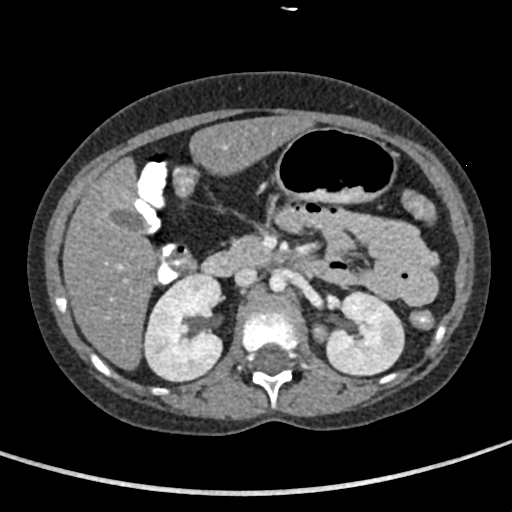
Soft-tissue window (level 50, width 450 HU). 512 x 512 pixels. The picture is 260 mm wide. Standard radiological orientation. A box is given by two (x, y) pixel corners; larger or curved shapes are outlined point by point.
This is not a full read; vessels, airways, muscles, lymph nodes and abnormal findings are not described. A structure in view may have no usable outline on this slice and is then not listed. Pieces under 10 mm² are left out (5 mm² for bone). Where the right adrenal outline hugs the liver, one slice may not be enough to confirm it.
CT, axial slice, female, 5 years old, with contrast.
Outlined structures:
Liver: outline (127, 156) (133, 162) (135, 173) (133, 202) (112, 205) (102, 219) (125, 235) (144, 236) (153, 249) (156, 263) (143, 321) (139, 363) (132, 371) (109, 360) (83, 334) (74, 315) (63, 273) (65, 239) (79, 203) (102, 175); outline (284, 115) (310, 118) (315, 123) (238, 173) (211, 173) (197, 166) (192, 158) (187, 138) (195, 132) (229, 122); 44.1 cm²
Gallbladder: outline (119, 205) (130, 206) (134, 208) (142, 216) (147, 224) (147, 229) (144, 233) (126, 233) (104, 219) (105, 214) (109, 209); 2.3 cm²
Small intestine: outline (153, 152) (166, 152) (168, 155) (167, 175) (162, 190) (165, 207) (155, 213) (161, 222) (160, 228) (155, 233) (146, 235) (149, 225) (142, 214) (134, 206) (134, 202) (138, 180) (144, 167) (143, 160); outline (285, 202) (338, 205) (351, 211) (413, 224) (439, 258) (440, 262) (431, 269) (438, 283) (436, 296) (426, 305) (411, 306) (401, 298) (382, 298) (365, 285) (336, 284) (275, 263) (275, 250) (293, 250) (312, 258) (321, 258) (325, 254) (324, 237) (319, 231) (306, 228) (297, 233) (287, 233) (275, 225) (273, 216) with a hole (346, 229) (375, 258) (372, 269) (357, 270) (343, 259) (347, 251) (356, 249); 31.1 cm²
Right kidney: outline (195, 274) (213, 278) (220, 285) (221, 294) (198, 316) (189, 316) (182, 321) (188, 325) (182, 337) (190, 340) (203, 332) (210, 332) (220, 339) (222, 350) (217, 361) (205, 373) (189, 380) (170, 381) (155, 373) (148, 364) (144, 347) (146, 328) (162, 296) (180, 280); 15.0 cm²
Large intestine: outline (174, 242) (181, 242) (188, 247) (197, 263) (196, 271) (183, 277) (175, 277) (165, 285) (156, 284) (156, 249) (164, 244); outline (181, 164) (187, 164) (192, 166) (198, 172) (198, 177) (193, 188) (193, 193) (188, 198) (185, 199) (177, 197) (174, 194) (173, 190) (173, 172) (174, 169); outline (406, 189) (411, 189) (421, 194) (432, 203) (436, 213) (436, 220) (432, 225) (425, 221) (414, 218) (404, 206) (401, 201) (401, 197); outline (417, 310) (427, 310) (432, 314) (433, 323) (430, 328) (426, 330) (418, 329) (411, 324) (409, 316) (411, 313); 8.6 cm²
Duodenum: outline (219, 252) (239, 268) (228, 276) (217, 276) (204, 273) (201, 270) (202, 263) (208, 257); 1.6 cm²
Pancreas: outline (247, 234) (254, 234) (258, 236) (261, 239) (261, 245) (264, 248) (267, 248) (272, 251) (272, 257) (258, 263) (249, 265) (238, 265) (223, 253) (230, 250) (232, 243) (236, 239); 2.7 cm²
Spinal canal: outline (268, 345) (276, 345) (280, 347) (287, 357) (286, 366) (282, 370) (273, 374) (261, 371) (255, 364) (255, 356) (257, 352)
Stomach: outline (324, 127) (368, 136) (393, 154) (395, 177) (383, 195) (367, 202) (339, 204) (296, 201) (281, 192) (276, 182) (281, 154) (304, 133); 19.5 cm²
Left kidney: outline (353, 292) (380, 299) (393, 311) (402, 325) (402, 349) (394, 363) (378, 373) (356, 375) (338, 370) (328, 360) (326, 342) (324, 340) (320, 343) (312, 335) (315, 322) (325, 325) (329, 332) (339, 328) (348, 335) (359, 332) (358, 325) (349, 320) (341, 309) (343, 300); 12.7 cm²
Bones: (56, 298)-(65, 311); (92, 355)-(109, 374); (153, 388)-(167, 393); outline (269, 312) (281, 315) (283, 319) (291, 326) (292, 335) (296, 341) (295, 345) (289, 349) (286, 349) (276, 342) (268, 341) (254, 350) (247, 349) (243, 342) (245, 324) (252, 317); outline (287, 370) (290, 371) (291, 378) (288, 381) (283, 382) (277, 389) (275, 403) (273, 406) (267, 390) (262, 385) (255, 383) (253, 381) (253, 375) (255, 372) (261, 372) (273, 377); (380, 374)-(395, 382); (436, 327)-(444, 340)
Skin surface: outline (268, 71) (317, 74) (365, 88) (410, 113) (450, 151) (469, 178) (487, 225) (490, 278) (481, 325) (463, 361) (439, 390) (416, 406) (365, 427) (322, 432) (267, 423) (223, 437) (182, 437) (137, 429) (106, 413) (83, 395) (59, 368) (46, 346) (28, 288) (28, 242) (34, 216) (47, 187) (70, 155) (92, 131) (128, 104) (158, 90) (198, 78)